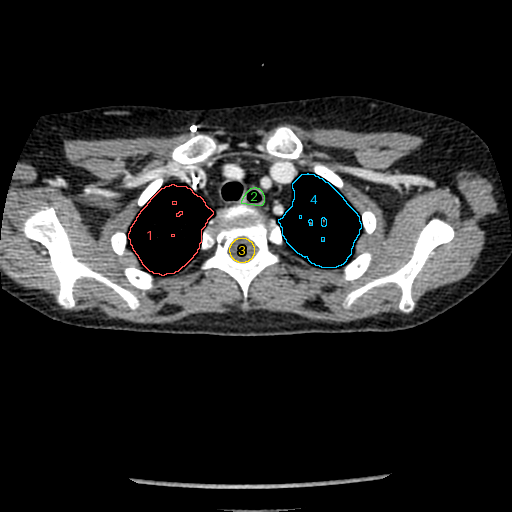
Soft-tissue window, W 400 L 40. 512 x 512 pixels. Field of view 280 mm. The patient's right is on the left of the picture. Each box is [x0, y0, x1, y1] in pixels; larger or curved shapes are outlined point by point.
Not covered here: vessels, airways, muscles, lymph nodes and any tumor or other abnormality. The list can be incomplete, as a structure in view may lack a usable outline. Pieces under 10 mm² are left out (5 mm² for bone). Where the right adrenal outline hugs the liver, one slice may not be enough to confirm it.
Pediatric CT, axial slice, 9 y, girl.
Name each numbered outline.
1: right lung
2: esophagus
3: spinal canal
4: left lung
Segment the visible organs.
- Spinal canal: outline 237,238 246,238 251,241 254,246 254,254 252,258 248,261 238,262 234,260 230,255 229,247 231,243
- Right lung: outline 171,184 190,188 203,199 213,214 201,230 201,242 193,257 178,271 161,275 149,271 142,264 130,244 128,233 150,199 161,188
- Left lung: outline 307,173 328,182 359,216 361,228 351,254 343,264 336,267 321,267 311,263 306,256 297,253 282,235 278,219 292,205 292,183 301,174
- Esophagus: outline 253,187 259,188 262,191 264,195 264,202 262,205 241,203 241,200 245,193 250,188
- Bones: outline 50,208 53,208 55,216 68,238 73,257 91,271 132,294 138,304 135,307 132,308 112,287 91,276 80,276 73,283 72,298 74,303 72,306 66,306 59,301 60,281 51,266 49,251 41,242 28,237 24,230 26,222 32,216; [111, 232, 125, 254]; outline 130,267 138,269 149,275 151,278 151,286 146,289 142,289 133,285 125,274 126,269; [138, 178, 162, 205]; outline 196,136 202,136 211,139 215,145 214,149 201,161 197,161 191,164 176,161 172,156 174,150 178,146 184,144; [202, 233, 214, 248]; outline 258,224 261,224 266,231 267,250 275,256 277,260 267,265 252,278 248,284 246,295 244,295 244,291 238,281 226,271 216,267 205,268 204,266 207,261 216,254 219,244 217,237 222,231 238,228 243,229 with a hole 238,235 246,235 259,248 256,255 247,263 235,262 226,252 230,242; [226, 206, 253, 217]; outline 280,128 289,129 299,140 301,144 301,151 296,158 280,157 269,152 267,148 267,143; [270, 227, 281, 243]; [314, 166, 342, 187]; outline 363,253 368,253 370,255 369,263 365,271 355,279 346,279 345,269 358,256; outline 435,219 447,224 453,230 454,234 448,242 437,245 431,251 432,252 428,254 421,269 413,279 410,288 413,305 405,303 403,309 400,308 399,304 402,298 402,289 396,282 391,281 369,288 348,304 347,298 352,292 370,282 389,276 402,268 412,258 422,230; [362, 212, 376, 233]
- Skin surface: outline 337,95 374,98 447,116 470,128 489,152 510,213 510,260 473,293 443,313 414,327 395,331 255,336 138,332 64,323 38,312 1,288 1,210 26,143 45,117 115,105 208,109